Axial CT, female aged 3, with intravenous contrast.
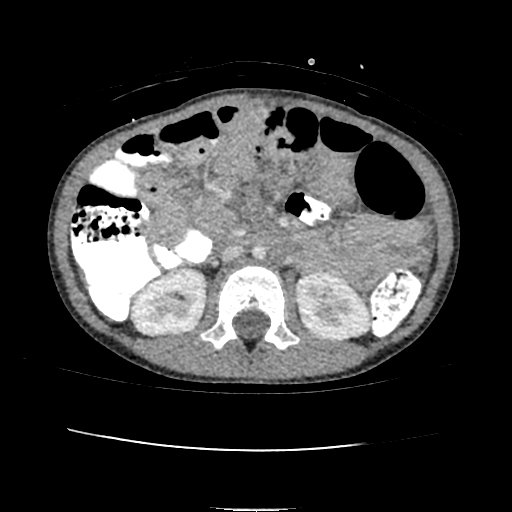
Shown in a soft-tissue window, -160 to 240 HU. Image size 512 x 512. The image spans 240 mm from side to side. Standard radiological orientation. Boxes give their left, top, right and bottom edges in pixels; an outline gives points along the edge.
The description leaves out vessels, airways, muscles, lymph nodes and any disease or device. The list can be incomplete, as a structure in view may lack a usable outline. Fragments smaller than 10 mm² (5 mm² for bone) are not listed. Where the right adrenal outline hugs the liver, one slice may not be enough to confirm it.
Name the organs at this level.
Large bowel, small bowel, right kidney, vertebral canal and left kidney.
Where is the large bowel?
Outline (86, 182) (119, 196) (137, 198) (149, 210) (147, 243) (161, 272) (134, 296) (122, 321) (112, 319) (96, 306) (86, 275) (72, 252) (71, 210) (80, 187); left=282, top=189, right=333, bottom=226; outline (375, 140) (383, 140) (401, 151) (424, 182) (425, 205) (420, 213) (411, 219) (399, 220) (378, 215) (367, 209) (358, 197) (353, 176) (354, 163) (359, 152); left=369, top=268, right=421, bottom=336.
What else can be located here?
Small bowel: outline (241, 100) (296, 104) (319, 114) (354, 122) (371, 131) (375, 136) (353, 158) (353, 198) (345, 208) (349, 212) (364, 212) (393, 221) (420, 218) (425, 225) (426, 264) (418, 269) (396, 267) (370, 290) (361, 291) (330, 271) (304, 269) (291, 257) (237, 237) (200, 263) (165, 269) (149, 243) (150, 207) (136, 195) (117, 193) (94, 181) (90, 174) (119, 144) (140, 131) (211, 106) with a hole (294, 187) (301, 187) (331, 203) (335, 207) (331, 220) (312, 228) (286, 215) (280, 209) (281, 203)
Right kidney: outline (184, 268) (199, 270) (205, 278) (206, 298) (198, 322) (182, 332) (164, 335) (146, 335) (139, 332) (130, 320) (130, 308) (136, 297) (154, 280)
Vertebral canal: left=235, top=310, right=267, bottom=339
Left kidney: outline (310, 273) (330, 274) (347, 284) (362, 299) (369, 314) (369, 326) (364, 333) (350, 338) (327, 338) (316, 335) (306, 328) (298, 309) (296, 287) (299, 280)
Bone: outline (247, 266) (265, 268) (278, 279) (284, 298) (283, 321) (288, 330) (299, 339) (296, 343) (280, 349) (267, 341) (265, 335) (271, 320) (268, 314) (259, 308) (242, 308) (236, 312) (231, 320) (236, 336) (220, 348) (216, 348) (209, 340) (202, 338) (201, 334) (210, 330) (218, 320) (219, 296) (228, 278)
Body surface (skin): outline (236, 87) (310, 94) (384, 122) (424, 147) (449, 182) (457, 207) (459, 248) (447, 295) (432, 321) (414, 341) (364, 373) (307, 385) (218, 385) (171, 379) (126, 360) (98, 342) (74, 319) (58, 292) (49, 262) (48, 222) (57, 187) (75, 157) (91, 142) (112, 130) (171, 110) (200, 96)